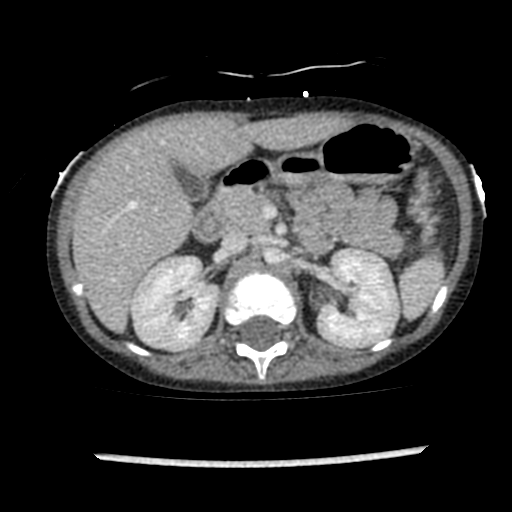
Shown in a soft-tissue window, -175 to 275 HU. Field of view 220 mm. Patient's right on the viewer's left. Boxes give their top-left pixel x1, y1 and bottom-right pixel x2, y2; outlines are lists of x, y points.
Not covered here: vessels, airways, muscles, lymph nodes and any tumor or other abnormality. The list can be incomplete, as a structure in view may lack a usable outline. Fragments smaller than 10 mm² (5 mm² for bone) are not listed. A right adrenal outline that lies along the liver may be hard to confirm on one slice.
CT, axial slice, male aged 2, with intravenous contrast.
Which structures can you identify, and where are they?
| Label | Position |
|---|---|
| Liver | outline [316, 116, 342, 118, 355, 123, 323, 139, 294, 148, 269, 150, 251, 141, 252, 150, 248, 154, 204, 177, 175, 155, 169, 156, 163, 169, 183, 200, 192, 207, 189, 233, 179, 247, 155, 260, 131, 289, 123, 331, 116, 334, 109, 329, 87, 300, 73, 254, 76, 209, 102, 158, 126, 138, 165, 122, 216, 117, 245, 118, 256, 122] |
| Right kidney | outline [172, 255, 198, 256, 203, 262, 202, 274, 219, 288, 213, 319, 200, 341, 195, 347, 176, 353, 142, 342, 134, 331, 130, 317, 132, 292, 143, 275, 157, 261] |
| Gallbladder | outline [171, 156, 178, 159, 207, 183, 208, 192, 206, 197, 197, 201, 189, 201, 182, 196, 174, 181, 165, 169, 168, 160] |
| Duodenum | outline [252, 156, 259, 156, 273, 162, 279, 182, 238, 191, 231, 200, 227, 211, 229, 223, 226, 230, 210, 243, 200, 241, 192, 233, 196, 216, 214, 194, 223, 174] |
| Pancreas | x1=229 y1=190 x2=272 y2=233 |
| Vertebral canal | x1=240 y1=316 x2=280 y2=347 |
| Stomach | outline [360, 122, 375, 122, 397, 128, 417, 143, 419, 152, 406, 175, 381, 182, 319, 179, 303, 185, 287, 185, 280, 180, 277, 167, 279, 157, 293, 152, 316, 151, 323, 142] |
| Small bowel | outline [317, 182, 345, 183, 354, 195, 362, 188, 376, 185, 382, 195, 391, 195, 397, 205, 392, 226, 404, 237, 399, 255, 394, 259, 379, 250, 349, 244, 340, 238, 336, 238, 333, 248, 324, 254, 315, 254, 307, 249, 292, 231, 295, 213, 284, 196, 287, 188, 305, 187] |
| Left kidney | outline [345, 247, 361, 248, 380, 255, 389, 266, 399, 294, 400, 314, 390, 336, 361, 349, 339, 347, 317, 331, 317, 315, 326, 303, 336, 306, 342, 314, 355, 316, 348, 303, 350, 298, 357, 295, 358, 286, 351, 280, 345, 284, 336, 279, 328, 266, 331, 255] |
| Spleen | x1=398 y1=252 x2=444 y2=321 |
| Large bowel | x1=406 y1=167 x2=441 y2=246 |
| Bone | x1=74 y1=285 x2=81 y2=291; x1=128 y1=344 x2=148 y2=355; outline [255, 273, 269, 275, 278, 279, 288, 290, 295, 307, 295, 314, 288, 323, 283, 324, 266, 314, 254, 314, 237, 324, 231, 323, 226, 318, 227, 308, 237, 310, 230, 299, 237, 283, 245, 276]; outline [281, 341, 287, 344, 286, 350, 283, 354, 276, 355, 269, 361, 265, 369, 263, 378, 259, 376, 254, 361, 246, 355, 239, 355, 236, 350, 237, 344, 243, 343, 252, 349, 261, 352, 267, 350]; x1=373 y1=339 x2=390 y2=350; x1=432 y1=286 x2=446 y2=311 |
| Body surface (skin) | outline [285, 95, 329, 95, 369, 102, 431, 127, 463, 154, 478, 176, 485, 206, 477, 270, 463, 304, 448, 326, 415, 356, 385, 373, 343, 387, 283, 393, 192, 393, 155, 387, 126, 375, 81, 340, 64, 317, 52, 289, 46, 232, 50, 201, 60, 174, 86, 148, 119, 126, 156, 108, 187, 100] |